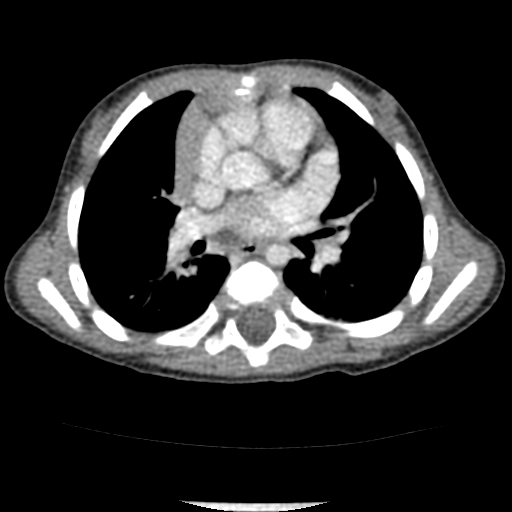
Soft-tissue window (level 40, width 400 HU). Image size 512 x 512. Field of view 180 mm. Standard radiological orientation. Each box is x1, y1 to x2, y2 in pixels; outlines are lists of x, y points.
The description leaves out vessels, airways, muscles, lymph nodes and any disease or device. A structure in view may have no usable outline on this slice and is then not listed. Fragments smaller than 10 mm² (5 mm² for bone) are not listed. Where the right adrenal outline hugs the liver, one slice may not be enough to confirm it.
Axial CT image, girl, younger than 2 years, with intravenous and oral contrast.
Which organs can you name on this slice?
Right lung, heart, esophagus, vertebral canal and left lung.
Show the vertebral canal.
At x1=239 y1=309 x2=273 y2=341.
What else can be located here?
- Right lung: outline [180, 92, 188, 92, 191, 96, 175, 126, 171, 186, 166, 188, 160, 184, 159, 192, 151, 197, 154, 200, 163, 198, 177, 210, 165, 237, 163, 267, 158, 275, 146, 280, 150, 288, 141, 306, 150, 302, 156, 284, 168, 276, 172, 275, 177, 283, 182, 278, 197, 277, 197, 262, 206, 256, 223, 258, 228, 268, 217, 290, 198, 315, 183, 323, 139, 329, 119, 321, 94, 295, 80, 257, 80, 218, 92, 178, 124, 129, 145, 109]
- Heart: outline [250, 99, 277, 99, 301, 106, 319, 120, 335, 146, 338, 180, 333, 197, 313, 222, 288, 235, 250, 237, 225, 231, 203, 213, 193, 193, 192, 156, 203, 131, 226, 108]
- Esophagus: x1=238 y1=242 x2=258 y2=256
- Left lung: outline [304, 88, 318, 90, 333, 98, 367, 124, 392, 151, 415, 194, 421, 216, 419, 263, 404, 293, 386, 310, 367, 313, 360, 305, 356, 311, 344, 314, 313, 307, 284, 277, 292, 261, 304, 262, 321, 286, 321, 302, 325, 304, 328, 289, 323, 275, 328, 271, 335, 272, 351, 257, 343, 254, 354, 230, 354, 221, 371, 204, 381, 202, 377, 198, 378, 179, 372, 174, 371, 191, 365, 199, 346, 213, 324, 215, 342, 180, 340, 146, 316, 106, 299, 93]
- Bone: outline [41, 279, 48, 280, 71, 309, 79, 323, 79, 325, 76, 328, 73, 328, 65, 318, 42, 295, 38, 288, 38, 282]; x1=67 y1=188 x2=83 y2=245; x1=69 y1=265 x2=88 y2=304; x1=93 y1=310 x2=126 y2=340; outline [142, 92, 145, 93, 151, 102, 139, 110, 122, 128, 109, 146, 103, 152, 100, 152, 99, 150, 102, 143, 114, 124, 128, 106]; outline [211, 304, 213, 304, 215, 307, 217, 312, 217, 318, 193, 346, 189, 347, 186, 345, 165, 344, 161, 343, 158, 340, 159, 338, 169, 332, 185, 328, 195, 322, 207, 311]; x1=205 y1=320 x2=245 y2=354; x1=226 y1=261 x2=277 y2=303; outline [278, 311, 281, 311, 290, 322, 296, 324, 302, 330, 307, 332, 311, 337, 311, 341, 309, 345, 304, 349, 301, 349, 294, 345, 290, 345, 288, 343, 280, 343, 265, 352, 267, 355, 267, 361, 264, 364, 253, 366, 250, 364, 246, 356, 246, 352, 249, 352, 251, 349, 257, 351, 267, 342, 276, 329, 275, 314]; x1=291 y1=297 x2=322 y2=321; outline [335, 82, 337, 82, 345, 88, 361, 103, 371, 117, 371, 122, 364, 119, 343, 101, 329, 93]; outline [395, 311, 400, 312, 401, 317, 399, 322, 389, 331, 381, 335, 373, 337, 359, 337, 354, 335, 353, 332, 346, 326, 350, 324, 356, 324, 372, 320]; x1=396 y1=144 x2=424 y2=196; x1=410 y1=266 x2=431 y2=303; x1=424 y1=216 x2=438 y2=258; outline [471, 262, 475, 265, 476, 268, 475, 275, 471, 281, 454, 297, 444, 310, 432, 322, 427, 323, 426, 318, 434, 306, 458, 274, 463, 270, 467, 264]
- Body surface (skin): outline [279, 58, 319, 60, 347, 68, 384, 89, 406, 112, 451, 197, 496, 246, 505, 261, 505, 282, 494, 302, 476, 321, 434, 347, 374, 371, 325, 374, 286, 382, 209, 383, 157, 376, 94, 357, 37, 329, 1, 299, 1, 268, 41, 220, 74, 134, 105, 96, 137, 76, 168, 66]